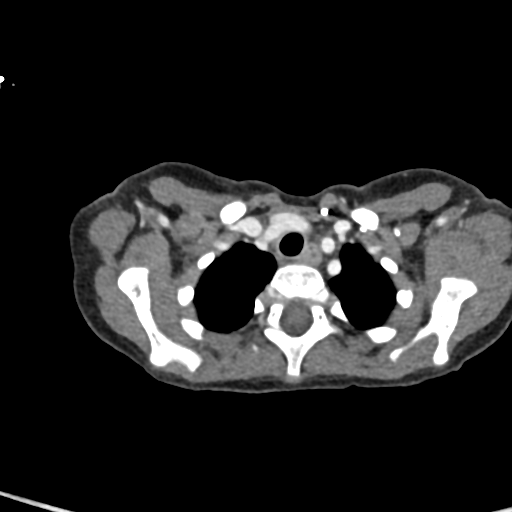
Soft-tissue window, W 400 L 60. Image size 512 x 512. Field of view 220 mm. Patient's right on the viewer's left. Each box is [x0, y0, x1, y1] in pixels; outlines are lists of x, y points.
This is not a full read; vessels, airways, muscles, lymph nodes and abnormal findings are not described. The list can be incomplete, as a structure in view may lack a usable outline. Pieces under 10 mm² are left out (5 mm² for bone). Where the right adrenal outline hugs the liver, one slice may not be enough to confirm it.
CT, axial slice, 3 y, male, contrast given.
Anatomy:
Spinal canal: outline 295,302 300,302 307,309 310,315 310,322 308,327 304,331 292,334 288,333 283,328 281,324 281,319 285,309
Right lung: outline 240,243 249,244 261,252 270,254 275,262 275,269 270,279 253,298 251,315 242,325 228,331 210,329 200,319 200,312 194,301 196,289 209,266
Left lung: outline 347,244 359,246 375,264 380,266 395,292 393,304 382,321 371,327 358,327 348,318 340,298 330,284 331,280 342,272 340,255
Esophagus: [299, 242, 322, 266]
Skeleton: outline 131,267 143,267 148,271 149,310 157,330 173,343 192,351 200,359 199,364 192,371 177,359 172,359 164,365 156,365 150,360 152,348 148,334 137,316 132,301 118,286 118,278; [177, 285, 193, 305]; [181, 319, 202, 339]; [197, 252, 214, 268]; [220, 201, 245, 223]; [255, 300, 261, 311]; outline 275,303 282,305 278,320 278,328 290,337 299,337 311,327 314,322 311,308 314,305 318,305 323,309 329,325 334,329 334,331 317,340 306,351 299,363 299,373 297,375 288,373 288,358 286,354 264,333 266,329 271,327 268,322 268,316 270,314 270,308; outline 288,265 304,265 316,270 319,273 323,281 323,286 327,292 327,297 325,300 319,301 299,296 286,297 275,288 272,289 272,294 270,294 269,288 277,271; [331, 301, 345, 320]; [351, 208, 378, 231]; [368, 327, 395, 342]; [380, 257, 397, 273]; [397, 289, 412, 307]; outline 446,277 468,280 476,287 476,291 460,304 456,324 446,343 447,359 443,363 438,364 435,363 433,359 439,343 438,335 435,332 431,332 415,341 414,339 429,323 432,317 433,304 441,289 441,280
Outer skin contour: outline 165,162 192,164 225,176 265,182 293,193 310,193 418,168 439,170 459,177 510,204 510,330 454,371 408,386 238,393 191,390 163,382 102,340 86,322 74,294 69,234 76,214 85,205 133,174